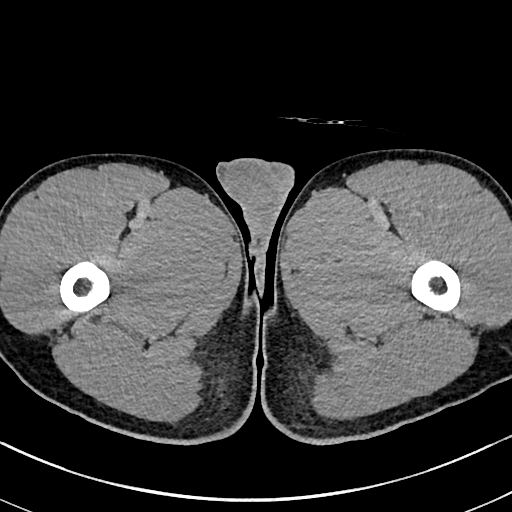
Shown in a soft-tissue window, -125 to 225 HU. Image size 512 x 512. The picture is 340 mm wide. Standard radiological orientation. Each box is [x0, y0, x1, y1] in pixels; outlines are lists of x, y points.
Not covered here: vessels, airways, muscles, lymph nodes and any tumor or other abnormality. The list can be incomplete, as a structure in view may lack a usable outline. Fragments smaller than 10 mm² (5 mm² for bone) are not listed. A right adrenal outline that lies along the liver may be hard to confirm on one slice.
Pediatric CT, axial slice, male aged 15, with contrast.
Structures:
- Gonad (testis): outline 239,159 250,159 258,162 272,177 274,175 269,168 271,165 285,165 292,172 293,178 289,185 283,186 277,181 275,182 279,190 280,204 275,220 265,233 260,233 254,229 243,205 234,199 224,187 223,174 226,166
- Skeleton: [59, 261, 109, 311]; [411, 260, 460, 310]
- Outer skin contour: outline 390,148 422,148 460,156 485,170 510,194 511,380 430,417 362,441 338,445 298,441 281,432 256,410 235,432 222,439 194,445 167,445 119,435 67,412 34,393 1,361 1,203 43,167 85,154 141,154 175,162 212,180 219,166 228,160 258,158 286,164 296,178 304,182 329,164 348,156